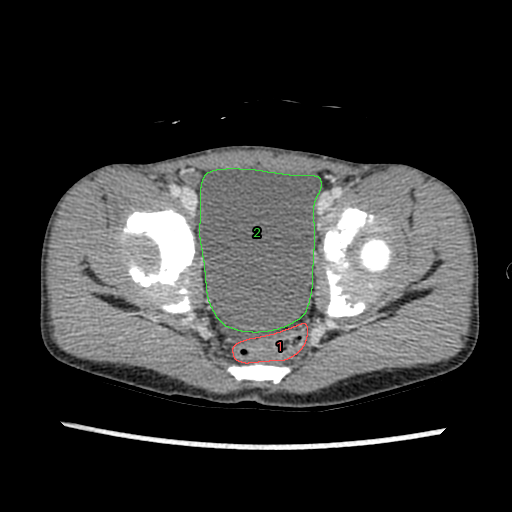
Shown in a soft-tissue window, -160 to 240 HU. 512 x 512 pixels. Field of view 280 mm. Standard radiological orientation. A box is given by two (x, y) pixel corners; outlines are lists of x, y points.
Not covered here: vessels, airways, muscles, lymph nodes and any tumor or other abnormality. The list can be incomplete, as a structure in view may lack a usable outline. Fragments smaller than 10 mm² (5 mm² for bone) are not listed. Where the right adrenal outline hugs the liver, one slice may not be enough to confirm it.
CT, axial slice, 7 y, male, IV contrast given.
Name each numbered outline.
1: rectum
2: urinary bladder
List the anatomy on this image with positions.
[{"structure": "small intestine", "location": ["(181, 171)-(199, 185)"]},
{"structure": "urinary bladder", "location": ["outline (226, 168) (320, 178) (321, 187) (313, 206) (314, 249) (309, 303) (299, 319) (284, 327) (252, 332) (225, 326) (208, 301) (199, 237) (200, 187) (207, 172)"]},
{"structure": "rectum", "location": ["(232, 323)-(307, 363)"]},
{"structure": "left femoral head", "location": ["(363, 242)-(388, 269)"]},
{"structure": "other bones", "location": ["outline (166, 210) (171, 210) (185, 219) (194, 243) (193, 257) (191, 263) (178, 274) (173, 285) (157, 281) (145, 287) (134, 281) (130, 270) (135, 268) (148, 277) (150, 274) (156, 275) (160, 271) (162, 263) (159, 246) (146, 232) (140, 234) (129, 230) (125, 232) (124, 230) (128, 228) (128, 218) (134, 212) (149, 213)", "(164, 297)-(190, 312)", "(228, 365)-(289, 383)", "outline (348, 208) (356, 208) (360, 211) (365, 212) (366, 217) (363, 225) (356, 228) (356, 231) (351, 240) (344, 248) (340, 249) (340, 251) (344, 255) (337, 260) (343, 263) (346, 262) (348, 265) (339, 267) (343, 264) (337, 264) (333, 260) (328, 258) (327, 253) (323, 247) (324, 240) (326, 234) (330, 230) (338, 233) (341, 231) (338, 227) (338, 224) (343, 217) (342, 215)", "outline (328, 271) (332, 274) (339, 276) (335, 284) (341, 289) (341, 292) (339, 294) (347, 296) (344, 298) (346, 304) (349, 304) (349, 306) (352, 308) (355, 304) (362, 303) (364, 305) (362, 311) (350, 316) (331, 316) (327, 312) (331, 295) (330, 285) (327, 277)"]},
{"structure": "skin surface", "location": ["outline (236, 145) (299, 150) (356, 162) (403, 164) (446, 184) (469, 214) (477, 247) (479, 325) (475, 345) (467, 359) (443, 375) (348, 403) (283, 408) (251, 403) (215, 403) (146, 391) (81, 371) (54, 357) (44, 343) (40, 326) (40, 266) (45, 231) (64, 193) (86, 174) (103, 166) (155, 162)"]}]